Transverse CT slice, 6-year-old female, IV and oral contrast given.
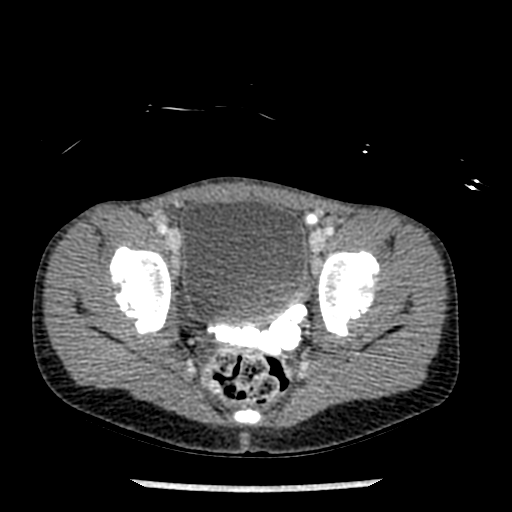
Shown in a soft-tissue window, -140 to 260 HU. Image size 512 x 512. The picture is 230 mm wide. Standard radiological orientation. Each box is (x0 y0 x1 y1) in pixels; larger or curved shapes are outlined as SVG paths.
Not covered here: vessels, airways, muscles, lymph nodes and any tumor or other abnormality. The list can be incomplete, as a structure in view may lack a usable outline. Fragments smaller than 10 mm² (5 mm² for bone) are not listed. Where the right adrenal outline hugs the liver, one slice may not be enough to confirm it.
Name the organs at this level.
Urinary bladder, rectum and small intestine.
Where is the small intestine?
Outline M305 282H310L313 285L310 309L301 329L299 341L292 349L276 351L247 345L220 337L215 333L216 327L221 324H238L245 320L275 316L296 297L297 291Z; (306 215 316 225).
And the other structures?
Urinary bladder: outline M236 202L274 204L289 210L299 223L306 256L303 279L291 301L270 319L245 322L206 319L192 308L186 295L181 224L184 214L198 204Z
Rectum: outline M236 345H253L270 350L280 357L290 371V381L285 390L264 402H234L208 388L202 381L204 366L220 350Z
Bones: outline M122 246L131 250L151 251L158 254L165 263L170 278L169 306L162 327L155 331L139 333L135 326L137 319L128 317L119 309L116 295L122 290V284L125 281L123 279L115 282L109 266L114 254Z; (234 409 260 423); outline M360 251L370 253L379 266L378 271L371 277L372 284L369 287L363 285L357 289L358 292H364L360 294L362 297H370L371 300L364 313L348 320V334L338 336L327 330L321 314L318 291L320 275L324 263L331 255Z
Skin surface: outline M222 176L266 180L345 201L383 206L413 218L435 234L451 261L459 318L457 376L452 389L439 404L416 417L330 451L295 457L257 454L220 457L183 451L107 423L75 409L52 391L39 370L34 354L32 304L40 260L54 235L70 220L97 204L142 198Z